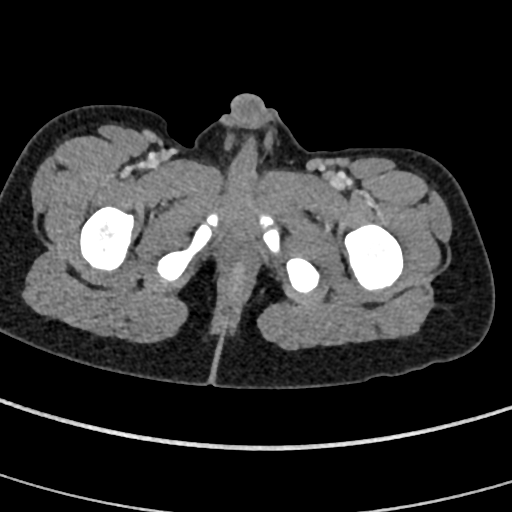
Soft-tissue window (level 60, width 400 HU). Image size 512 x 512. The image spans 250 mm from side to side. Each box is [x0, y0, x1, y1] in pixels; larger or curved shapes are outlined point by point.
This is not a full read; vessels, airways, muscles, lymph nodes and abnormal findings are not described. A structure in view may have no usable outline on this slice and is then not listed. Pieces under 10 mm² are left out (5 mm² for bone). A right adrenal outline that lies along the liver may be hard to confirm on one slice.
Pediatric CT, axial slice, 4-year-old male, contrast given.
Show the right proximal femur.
At [81, 207, 133, 267]; about 5.9 cm² on this slice.
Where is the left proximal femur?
Outline 365,226 377,226 383,229 397,242 400,249 401,270 392,282 381,287 371,288 362,284 356,277 350,263 349,251 345,242 346,236; about 6.5 cm² on this slice.
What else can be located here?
- Other bones: outline 203,224 208,226 211,230 211,235 205,244 191,257 178,277 174,280 167,280 162,277 157,270 159,261 167,254 187,249 190,246 197,230; [207, 214, 217, 226]; [260, 216, 272, 227]; [263, 229, 279, 251]; [286, 258, 319, 292]
- Outer skin contour: outline 244,95 254,96 268,105 310,148 403,147 431,156 454,176 477,222 494,284 491,323 482,340 470,352 411,373 383,377 349,388 240,392 176,387 109,375 49,357 1,337 1,182 28,141 43,125 64,112 83,106 127,105 153,112 177,137 187,140